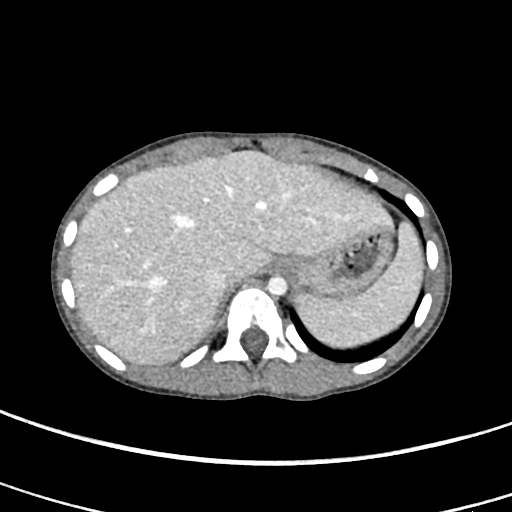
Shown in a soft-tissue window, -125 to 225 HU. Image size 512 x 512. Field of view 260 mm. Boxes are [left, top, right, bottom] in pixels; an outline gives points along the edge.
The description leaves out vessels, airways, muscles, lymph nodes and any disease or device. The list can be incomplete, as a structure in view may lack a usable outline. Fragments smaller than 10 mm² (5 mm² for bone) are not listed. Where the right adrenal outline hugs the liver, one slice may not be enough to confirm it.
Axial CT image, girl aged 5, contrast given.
Structures:
Liver at outline 238,151 253,151 277,162 304,165 324,172 369,197 386,213 394,228 370,229 318,255 277,253 264,266 232,283 227,283 226,275 221,271 210,269 202,279 202,287 207,297 216,303 217,317 202,338 166,363 141,364 122,357 92,334 76,298 71,267 76,237 84,216 113,188 131,176. Spinal canal at outline 253,327 261,329 266,333 268,337 268,341 265,348 260,353 257,354 251,354 247,352 241,340 243,332. Esophagus at [273, 256, 295, 275]. The spleen is at outline 404,220 415,232 422,260 419,287 404,319 389,332 359,345 337,347 320,340 300,316 295,295 339,300 366,291 396,257 399,226. Stomach at outline 377,230 386,231 391,235 392,250 380,274 365,289 347,297 331,298 306,291 297,284 296,268 299,259 322,256. Left lung: outline 299,325 311,341 315,343 326,354 314,350 303,339 298,327; outline 394,338 394,340 383,350 364,359 342,360 339,358 365,354 379,346 384,345; [387, 196, 409, 213]. Bones: [62, 280, 73, 305]; [64, 222, 76, 244]; [94, 175, 117, 194]; [97, 346, 123, 369]; [182, 348, 205, 366]; outline 251,288 260,290 270,299 281,321 282,328 285,330 292,326 305,345 304,351 295,351 292,361 277,356 266,357 264,355 269,337 257,323 249,325 240,334 239,343 246,354 245,359 218,361 214,358 215,354 226,344 228,338 228,316 233,300 240,292; [355, 358, 384, 373]; [365, 171, 376, 181]; [406, 195, 423, 215]; [416, 295, 431, 324]; [426, 242, 437, 267]. Skin surface at outline 197,131 290,132 316,136 374,158 420,191 445,234 451,261 451,288 439,326 414,357 373,385 329,397 291,400 255,396 211,401 132,388 107,375 81,351 62,322 52,292 52,248 66,210 83,187 112,162 156,140.